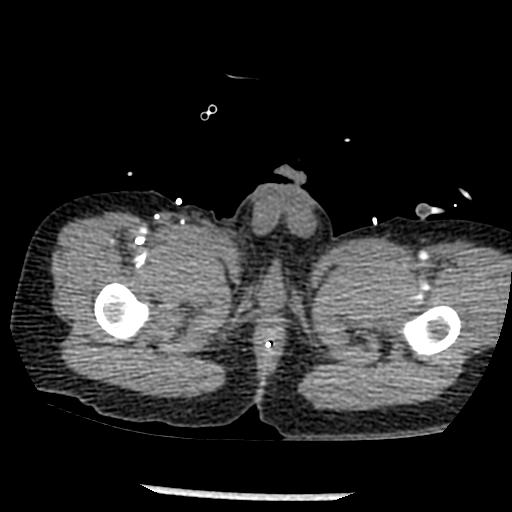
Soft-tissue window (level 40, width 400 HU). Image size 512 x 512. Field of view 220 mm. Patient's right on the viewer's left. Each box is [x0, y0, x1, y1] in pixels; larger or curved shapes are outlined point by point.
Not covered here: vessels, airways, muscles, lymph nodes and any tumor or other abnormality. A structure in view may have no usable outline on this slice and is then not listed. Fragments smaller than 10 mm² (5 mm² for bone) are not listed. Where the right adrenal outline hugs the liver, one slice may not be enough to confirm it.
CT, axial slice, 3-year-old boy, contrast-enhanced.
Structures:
Gonads (testes) at outline 263,199 271,200 276,204 278,208 278,218 271,229 265,233 257,234 251,228 251,217 256,203; outline 296,202 304,203 311,209 315,216 316,228 314,233 308,237 297,236 288,227 286,212 288,207. The bones are at outline 112,283 123,285 139,302 147,306 147,318 132,335 126,338 117,338 108,333 99,324 94,312 95,302 100,292 107,285; outline 437,306 447,306 456,313 460,321 459,333 454,341 445,349 433,354 420,354 412,347 403,329 408,322. The skin surface is at outline 287,169 296,170 302,176 327,215 341,228 357,228 430,210 510,231 510,305 479,379 444,426 418,436 351,441 291,439 253,417 212,428 178,428 107,417 72,399 51,393 36,383 14,337 12,307 29,243 51,212 82,196 120,190 155,192 214,212 227,212.